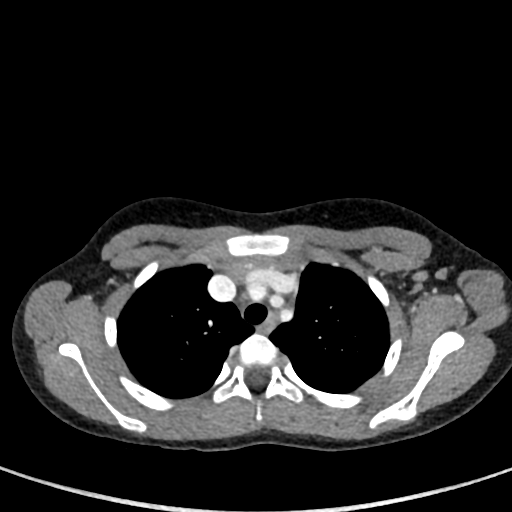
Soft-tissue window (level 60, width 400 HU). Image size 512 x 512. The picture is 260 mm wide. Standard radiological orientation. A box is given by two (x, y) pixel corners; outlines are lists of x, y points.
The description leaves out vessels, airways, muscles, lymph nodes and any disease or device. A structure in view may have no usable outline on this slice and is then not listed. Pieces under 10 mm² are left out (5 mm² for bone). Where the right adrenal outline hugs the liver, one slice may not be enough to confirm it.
Axial CT image, female aged 6, with contrast.
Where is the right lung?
Outline (191, 265) (204, 266) (211, 273) (205, 288) (214, 301) (230, 302) (241, 317) (249, 306) (258, 304) (261, 320) (253, 325) (249, 335) (229, 347) (219, 373) (205, 390) (186, 397) (168, 397) (144, 385) (131, 371) (118, 345) (118, 320) (129, 300) (150, 279) (166, 270); 31.5 cm².
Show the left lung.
Outline (311, 264) (350, 272) (369, 289) (385, 315) (387, 350) (383, 361) (374, 373) (348, 391) (325, 391) (307, 383) (296, 372) (290, 357) (270, 337) (281, 325) (294, 320) (302, 274); 26.2 cm².
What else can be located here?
Spinal canal: (244, 366)-(270, 389)
Thymus: outline (252, 256) (269, 256) (274, 258) (279, 263) (281, 269) (277, 270) (270, 267) (256, 266) (245, 273) (243, 281) (241, 283) (236, 283) (229, 276) (230, 267) (237, 260); 1.9 cm²
Esophagus: (256, 316)-(275, 334)
Bones: outline (64, 343) (72, 343) (77, 346) (83, 364) (89, 376) (107, 402) (122, 415) (142, 422) (145, 425) (145, 429) (143, 431) (137, 429) (130, 429) (120, 424) (117, 418) (91, 386) (84, 374) (82, 367) (73, 358) (62, 355) (59, 352) (59, 347); (104, 318)-(116, 346); outline (121, 377) (124, 377) (161, 397) (170, 404) (170, 407) (162, 410) (154, 409) (144, 405) (126, 389) (120, 379); (134, 262)-(157, 287); outline (237, 366) (243, 368) (243, 382) (248, 389) (250, 399) (239, 395) (232, 395) (222, 401) (215, 401) (214, 393) (232, 377) (234, 370); (216, 363)-(229, 383); (227, 235)-(288, 255); (240, 334)-(276, 364); outline (274, 366) (276, 366) (279, 369) (280, 374) (283, 378) (300, 391) (302, 396) (300, 401) (290, 399) (278, 393) (269, 397) (266, 396) (266, 390) (272, 378) (272, 368); outline (288, 363) (291, 365) (295, 374) (309, 387) (320, 392) (329, 394) (355, 396) (359, 398) (359, 401) (352, 406) (346, 408) (333, 407) (322, 402) (315, 395) (309, 393) (300, 387) (287, 376) (284, 371) (284, 368); (368, 277)-(388, 305); outline (446, 332) (457, 333) (463, 338) (464, 342) (461, 347) (448, 353) (441, 360) (438, 368) (419, 395) (415, 406) (415, 414) (409, 419) (390, 418) (378, 423) (374, 427) (370, 427) (370, 421) (375, 415) (404, 398) (414, 388) (428, 364) (428, 357) (432, 344); (384, 340)-(401, 375)
Skin surface: outline (154, 197) (187, 198) (252, 212) (354, 197) (385, 200) (408, 208) (510, 274) (510, 374) (474, 408) (448, 425) (419, 437) (362, 450) (327, 452) (281, 445) (255, 445) (224, 451) (175, 450) (125, 443) (76, 429) (50, 412) (24, 381) (12, 345) (16, 311) (31, 286) (74, 254) (109, 217) (134, 202)